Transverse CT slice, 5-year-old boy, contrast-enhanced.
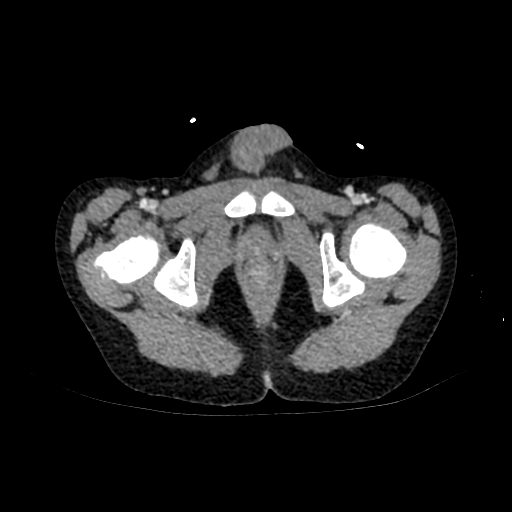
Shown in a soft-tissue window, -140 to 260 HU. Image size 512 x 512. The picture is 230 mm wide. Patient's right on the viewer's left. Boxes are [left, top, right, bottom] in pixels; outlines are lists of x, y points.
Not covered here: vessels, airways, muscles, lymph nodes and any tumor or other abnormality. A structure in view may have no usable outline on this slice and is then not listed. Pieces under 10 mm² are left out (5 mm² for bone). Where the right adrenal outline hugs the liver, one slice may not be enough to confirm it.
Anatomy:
The right proximal femur is at [95, 236, 157, 282]; 3.8 cm². The gonad (testis) is at [202, 163, 220, 180]. Prostate: [241, 231, 272, 257]; 1.4 cm². Rectum: [243, 259, 275, 309]; 2.7 cm². The left proximal femur is at [350, 225, 404, 277]; 4.6 cm². Other bones at [154, 239, 197, 307]; [224, 192, 256, 217]; [261, 192, 294, 216]; outline 325,233 330,233 333,236 336,258 340,262 343,262 351,273 364,284 364,289 361,293 352,296 343,303 331,307 327,305 322,298 324,277 320,255 320,244. Skin surface: outline 254,125 281,129 311,160 331,173 342,176 389,175 423,182 440,195 450,212 457,253 449,299 411,373 398,387 381,397 356,403 306,403 271,397 244,406 213,407 142,393 122,382 109,368 65,290 56,260 55,232 62,205 74,189 103,177 155,178 175,174 221,138.